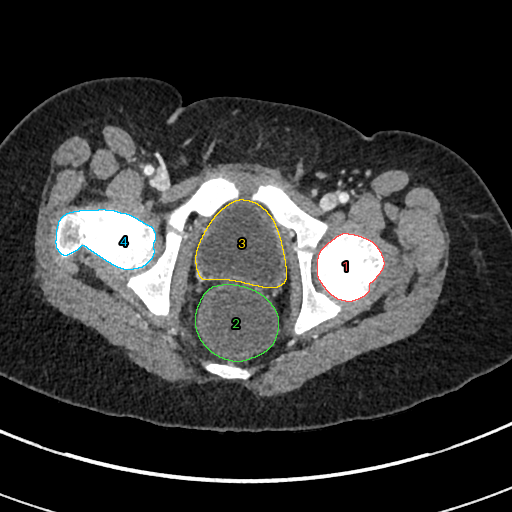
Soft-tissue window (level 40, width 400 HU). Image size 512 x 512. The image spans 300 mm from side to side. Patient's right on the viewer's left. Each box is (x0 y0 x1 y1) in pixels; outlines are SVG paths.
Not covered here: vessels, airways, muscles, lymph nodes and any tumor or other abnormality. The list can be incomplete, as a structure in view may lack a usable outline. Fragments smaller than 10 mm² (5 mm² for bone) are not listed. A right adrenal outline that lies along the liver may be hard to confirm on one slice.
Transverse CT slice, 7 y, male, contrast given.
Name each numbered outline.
1: left proximal femur
2: rectum
3: urinary bladder
4: right proximal femur
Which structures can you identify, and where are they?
Right proximal femur: outline M98 209L129 214L153 228L154 253L145 265L123 269L83 245L67 255L58 251L55 240L60 218L73 211Z; 15.4 cm². The urinary bladder is at outline M239 199L257 203L275 223L286 266V279L277 287H262L228 279H202L198 274L195 255L204 231L222 208Z; 21.1 cm². Rectum: outline M222 284L255 290L274 307L278 316V330L273 344L263 353L246 360L232 361L214 354L200 340L195 327L197 306L209 288Z; 17.7 cm². The left proximal femur is at outline M342 233L358 235L372 241L381 252L384 261L382 270L369 284V291L364 296L352 301L337 299L331 295L317 276V258L320 250Z; 11.9 cm². The other bones are at outline M172 231L180 236L181 240L170 279L169 309L165 315H157L148 308L142 299L128 285V282L130 278L149 270L157 262L165 251L166 236Z; outline M216 178H222L232 183L237 190V196L225 201L209 216L202 215L197 211L192 210L185 218L181 231L175 228L169 222L172 214L189 201L205 182Z; (206 364 248 378); outline M268 185L279 188L302 211L327 227L314 247L305 245L298 249L311 253L310 276L315 291L323 294L340 309L333 317L301 333H297L295 330L303 297L297 250L298 235L294 229L279 223L265 203L253 199L260 186Z. Skin surface at outline M121 76L161 80L188 100L234 96L301 106L332 116L363 132H412L455 152L477 173L510 220V362L448 395L396 415L294 433H201L167 429L135 419L105 417L70 407L2 380L1 138L52 95L89 80Z.